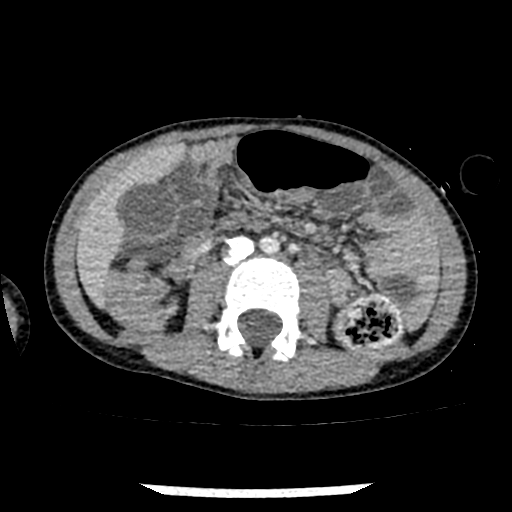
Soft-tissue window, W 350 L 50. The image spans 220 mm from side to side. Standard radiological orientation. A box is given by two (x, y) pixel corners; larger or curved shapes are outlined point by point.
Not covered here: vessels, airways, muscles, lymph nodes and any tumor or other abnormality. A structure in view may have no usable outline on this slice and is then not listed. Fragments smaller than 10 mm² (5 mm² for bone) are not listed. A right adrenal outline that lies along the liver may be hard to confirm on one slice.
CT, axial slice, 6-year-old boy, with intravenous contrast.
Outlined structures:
Liver: outline (179, 142) (185, 145) (185, 150) (171, 170) (154, 180) (129, 182) (115, 195) (113, 213) (123, 232) (105, 273) (103, 305) (100, 308) (86, 290) (78, 268) (78, 237) (84, 215) (100, 189) (120, 170) (153, 150). Gallbladder at outline (134, 182) (158, 183) (167, 187) (174, 195) (178, 207) (177, 219) (173, 228) (165, 235) (159, 237) (137, 235) (126, 230) (118, 221) (115, 214) (117, 195) (123, 188). The small intestine is at outline (230, 136) (235, 137) (232, 160) (230, 164) (216, 169) (218, 192) (210, 228) (191, 237) (175, 254) (163, 261) (114, 259) (124, 235) (158, 239) (174, 229) (180, 216) (180, 205) (167, 183) (168, 174) (180, 163) (190, 146); outline (376, 164) (385, 167) (415, 198) (437, 239) (437, 292) (427, 316) (411, 332) (398, 305) (366, 275) (362, 246) (382, 234) (359, 224) (360, 210) (322, 219) (314, 214) (311, 202) (291, 203) (283, 199) (298, 190) (327, 193) (364, 184) (370, 179); outline (318, 252) (325, 252) (332, 255) (344, 269) (350, 279) (350, 286) (346, 292) (348, 300) (343, 307) (336, 306) (331, 301) (330, 291) (325, 272) (317, 261). Large intestine: outline (130, 262) (144, 264) (144, 268) (151, 273) (168, 267) (173, 274) (166, 281) (169, 289) (159, 304) (165, 320) (165, 328) (162, 330) (144, 331) (128, 327) (112, 318) (106, 309) (104, 288) (108, 271) (122, 270); outline (260, 128) (296, 132) (354, 150) (369, 160) (371, 173) (364, 182) (329, 191) (295, 189) (280, 195) (259, 195) (248, 187) (238, 172) (234, 147) (244, 132); outline (369, 295) (383, 296) (395, 304) (403, 320) (403, 333) (396, 341) (382, 347) (368, 349) (346, 347) (337, 340) (333, 333) (334, 319) (345, 307). The right kidney is at (163, 295)-(177, 317). Skeleton at outline (259, 258) (271, 258) (281, 262) (297, 280) (299, 290) (296, 320) (299, 336) (295, 340) (293, 355) (286, 360) (274, 358) (277, 350) (271, 344) (282, 329) (282, 319) (276, 312) (264, 307) (250, 307) (237, 317) (237, 328) (244, 340) (238, 345) (240, 355) (233, 355) (228, 349) (221, 349) (218, 344) (220, 334) (216, 325) (228, 306) (225, 298) (232, 273) (243, 262). Outer skin contour: (1, 290)-(27, 329); outline (223, 116) (240, 119) (302, 117) (350, 128) (400, 154) (449, 197) (471, 241) (477, 288) (473, 311) (463, 335) (438, 365) (414, 379) (369, 393) (301, 401) (256, 401) (116, 367) (85, 351) (60, 328) (50, 314) (44, 296) (44, 253) (54, 217) (72, 185) (93, 162) (127, 140) (168, 124).